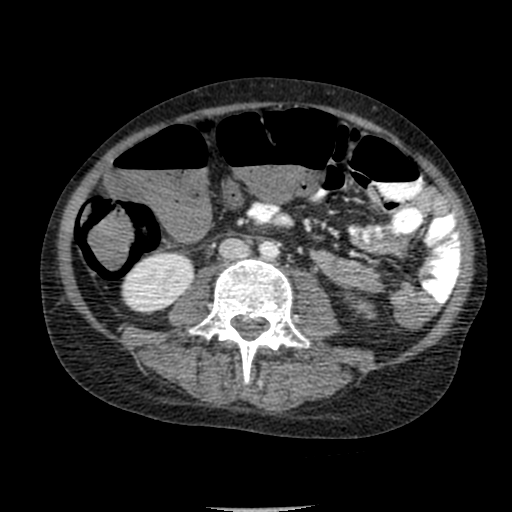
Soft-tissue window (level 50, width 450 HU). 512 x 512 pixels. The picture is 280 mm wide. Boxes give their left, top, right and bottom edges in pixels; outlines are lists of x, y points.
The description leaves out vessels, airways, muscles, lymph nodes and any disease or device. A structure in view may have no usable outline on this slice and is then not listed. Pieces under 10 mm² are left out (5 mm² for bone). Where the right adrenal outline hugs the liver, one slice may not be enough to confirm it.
CT, axial slice, 12-year-old boy, IV and oral contrast given.
Anatomy:
Small bowel: outline (370, 134) (386, 138) (410, 153) (432, 176) (453, 210) (459, 233) (460, 264) (448, 297) (437, 307) (407, 307) (384, 297) (343, 287) (325, 274) (310, 255) (310, 248) (323, 248) (356, 262) (364, 260) (362, 255) (350, 253) (347, 230) (357, 219) (342, 203) (329, 203) (285, 230) (257, 226) (245, 215) (246, 207) (252, 201) (292, 208) (322, 183) (330, 162) (342, 159) (360, 138)
Large bowel: outline (272, 106) (317, 108) (349, 123) (359, 133) (342, 154) (326, 164) (319, 183) (296, 200) (275, 201) (257, 195) (241, 197) (215, 219) (206, 238) (189, 246) (166, 243) (149, 251) (117, 280) (102, 277) (84, 264) (73, 239) (74, 222) (91, 189) (116, 156) (177, 122) (233, 110); left=393, top=310, right=435, bottom=330
Right kidney: outline (163, 252) (181, 254) (191, 261) (193, 266) (191, 281) (175, 300) (160, 309) (139, 311) (127, 306) (121, 297) (125, 278) (139, 261)
Left kidney: left=351, top=300, right=376, bottom=319
Bone: outline (244, 259) (271, 264) (283, 274) (291, 291) (291, 322) (309, 343) (301, 348) (280, 343) (276, 349) (258, 345) (247, 381) (244, 379) (241, 348) (237, 342) (221, 340) (216, 332) (207, 338) (189, 331) (212, 311) (216, 282) (220, 275) with a hole (247, 311) (251, 312) (251, 318) (263, 316) (270, 322) (269, 329) (252, 341) (244, 340) (229, 321)
Body surface (skin): outline (248, 77) (329, 83) (355, 90) (389, 106) (418, 127) (438, 147) (459, 177) (475, 209) (487, 256) (487, 281) (481, 306) (446, 391) (427, 411) (396, 429) (356, 439) (308, 439) (160, 421) (120, 409) (94, 396) (69, 375) (54, 351) (42, 308) (40, 260) (50, 217) (67, 183) (97, 148) (142, 112) (204, 85)